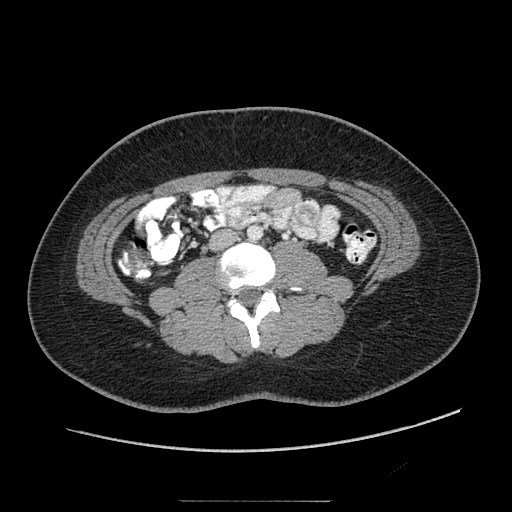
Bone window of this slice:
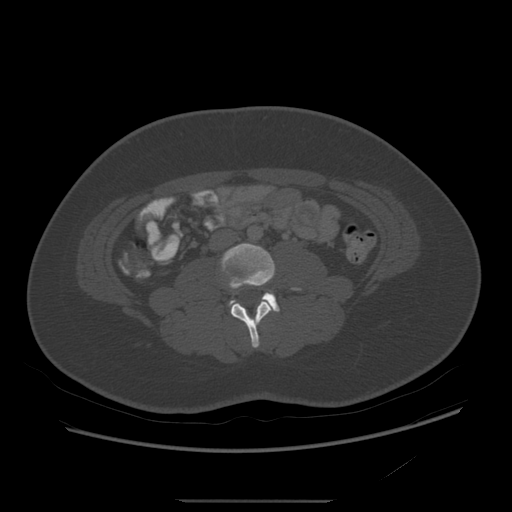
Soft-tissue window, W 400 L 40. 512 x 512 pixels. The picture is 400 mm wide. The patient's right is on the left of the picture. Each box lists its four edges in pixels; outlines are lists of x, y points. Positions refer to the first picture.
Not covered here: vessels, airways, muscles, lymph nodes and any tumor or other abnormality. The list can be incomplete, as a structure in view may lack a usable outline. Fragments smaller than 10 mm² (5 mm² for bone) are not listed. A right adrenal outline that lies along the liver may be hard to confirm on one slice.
Transverse CT slice, 16-year-old girl, IV and oral contrast given.
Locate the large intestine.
Outline (136, 242) (143, 243) (147, 246) (153, 263) (150, 275) (142, 282) (139, 282) (127, 275) (120, 268) (118, 263) (118, 258) (121, 252) (127, 246); outline (352, 223) (355, 223) (363, 230) (374, 232) (377, 236) (375, 244) (365, 258) (365, 260) (360, 264) (351, 263) (346, 258) (345, 255) (346, 247) (343, 238) (343, 232) (344, 229).
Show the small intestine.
Outline (168, 196) (175, 196) (177, 198) (166, 211) (162, 219) (157, 223) (158, 227) (164, 236) (168, 236) (171, 233) (171, 224) (177, 222) (181, 228) (182, 236) (173, 258) (169, 261) (157, 263) (152, 257) (149, 245) (136, 231) (134, 222) (138, 212) (147, 204) (153, 200); outline (242, 184) (272, 184) (280, 188) (294, 188) (301, 191) (304, 197) (313, 198) (322, 205) (336, 206) (340, 212) (336, 235) (325, 242) (309, 241) (289, 230) (275, 228) (261, 221) (242, 229) (219, 227) (208, 231) (202, 222) (207, 209) (192, 202) (190, 194) (207, 188).
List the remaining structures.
Bones: outline (242, 243) (260, 246) (273, 260) (275, 265) (274, 275) (264, 284) (259, 286) (242, 284) (236, 288) (232, 288) (230, 286) (230, 282) (233, 277) (236, 276) (239, 279) (243, 278) (247, 275) (245, 273) (246, 270) (243, 267) (240, 268) (236, 264) (226, 265) (223, 268) (221, 259) (227, 250); outline (267, 291) (274, 295) (279, 311) (270, 311) (256, 325) (256, 329) (259, 336) (259, 345) (257, 347) (253, 347) (251, 344) (251, 339) (249, 336) (250, 334) (247, 326) (240, 319) (234, 317) (230, 313) (231, 306) (229, 302) (230, 300) (235, 300) (244, 307) (247, 314) (251, 318) (253, 318) (256, 313) (255, 310) (257, 305) (261, 301) (261, 297)
Skin surface: outline (251, 106) (299, 108) (350, 122) (392, 146) (448, 198) (471, 234) (480, 271) (475, 308) (457, 344) (442, 360) (412, 380) (375, 397) (340, 407) (252, 399) (197, 413) (158, 413) (110, 399) (67, 375) (40, 347) (30, 322) (27, 301) (34, 255) (65, 196) (99, 156) (143, 126) (189, 112)